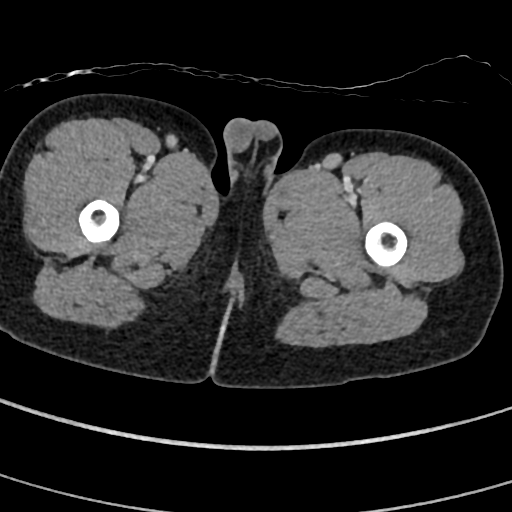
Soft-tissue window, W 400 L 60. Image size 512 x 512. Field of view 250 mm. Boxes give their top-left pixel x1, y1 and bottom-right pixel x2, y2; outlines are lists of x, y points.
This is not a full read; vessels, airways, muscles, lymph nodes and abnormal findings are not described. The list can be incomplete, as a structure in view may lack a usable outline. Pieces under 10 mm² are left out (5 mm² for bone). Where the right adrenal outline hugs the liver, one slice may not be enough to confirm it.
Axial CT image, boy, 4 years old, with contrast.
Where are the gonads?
Outline [233, 118, 244, 118, 248, 120, 253, 127, 253, 132, 249, 144, 245, 149, 238, 152, 231, 150, 227, 146, 224, 138, 224, 128, 228, 122]; x1=256 y1=121 x2=276 y2=140.
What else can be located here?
- Bone: outline [95, 200, 103, 200, 113, 206, 118, 213, 119, 220, 117, 229, 111, 237, 104, 241, 97, 242, 90, 241, 84, 235, 79, 223, 79, 217, 82, 210, 88, 204]; outline [381, 222, 390, 222, 397, 226, 403, 232, 406, 239, 406, 248, 403, 255, 394, 264, 387, 266, 377, 263, 366, 250, 367, 233, 371, 228]
- Body surface (skin): outline [96, 92, 160, 100, 185, 110, 214, 131, 224, 128, 226, 122, 235, 116, 269, 119, 279, 128, 277, 131, 287, 158, 294, 157, 320, 136, 357, 128, 408, 132, 447, 148, 469, 167, 483, 188, 501, 248, 501, 293, 483, 337, 460, 359, 418, 373, 356, 381, 317, 391, 248, 392, 210, 383, 166, 385, 109, 375, 42, 355, 1, 334, 1, 158, 25, 125, 40, 111, 64, 98]